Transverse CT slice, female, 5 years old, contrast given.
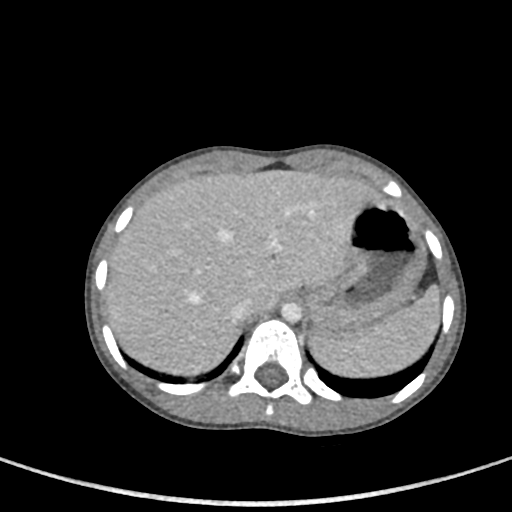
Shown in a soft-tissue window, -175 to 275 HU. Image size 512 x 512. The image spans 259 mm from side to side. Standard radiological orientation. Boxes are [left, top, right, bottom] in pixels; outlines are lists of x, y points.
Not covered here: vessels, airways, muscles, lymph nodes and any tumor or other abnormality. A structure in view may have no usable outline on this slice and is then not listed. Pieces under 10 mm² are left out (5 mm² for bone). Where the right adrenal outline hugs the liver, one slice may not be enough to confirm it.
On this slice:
[{"structure": "spinal canal", "location": ["[256, 362, 285, 388]"]},
{"structure": "left lung", "location": ["outline 416,368 420,369 419,372 402,387 391,393 387,393 385,395 378,395 375,397 358,397 354,395 346,395 327,385 320,377 321,373 323,372 327,376 332,376 345,383 349,382 351,384 363,385 367,383 372,384 378,382 389,382 409,373"]},
{"structure": "liver", "location": ["outline 276,169 350,178 375,188 385,196 366,200 354,209 339,272 329,279 282,291 272,301 256,309 222,360 202,373 180,375 162,371 126,352 112,329 106,290 113,253 138,208 155,193 186,178"]},
{"structure": "spleen", "location": ["outline 435,283 440,290 437,331 424,353 406,367 377,376 349,377 328,370 312,354 309,337 313,327 333,335 363,330 399,311"]},
{"structure": "stomach", "location": ["outline 373,200 391,202 413,220 425,242 425,269 413,292 395,309 354,329 326,330 309,316 304,295 308,289 334,279 343,270 353,216 359,207"]},
{"structure": "skeleton", "location": ["[96, 261, 107, 287]", "[103, 327, 123, 365]", "[116, 208, 131, 230]", "[160, 384, 201, 395]", "outline 271,320 282,322 294,334 301,359 299,374 302,377 308,370 313,370 318,378 338,395 337,399 323,397 308,386 305,389 310,399 306,403 301,403 287,394 273,397 254,392 236,395 230,393 230,389 244,373 246,350 254,331 262,323 with a hole 268,359 277,360 289,376 283,385 271,393 254,378 257,367", "[385, 182, 400, 195]", "[394, 375, 423, 402]", "[426, 232, 441, 257]", "[443, 297, 453, 329]"]},
{"structure": "outer skin contour", "location": ["outline 315,144 351,148 388,166 413,189 444,230 455,253 465,292 463,333 446,373 430,392 397,417 347,435 304,437 268,429 202,429 176,423 153,412 113,379 90,339 84,304 86,268 102,224 137,182 160,165 187,152 212,146 280,150"]}]